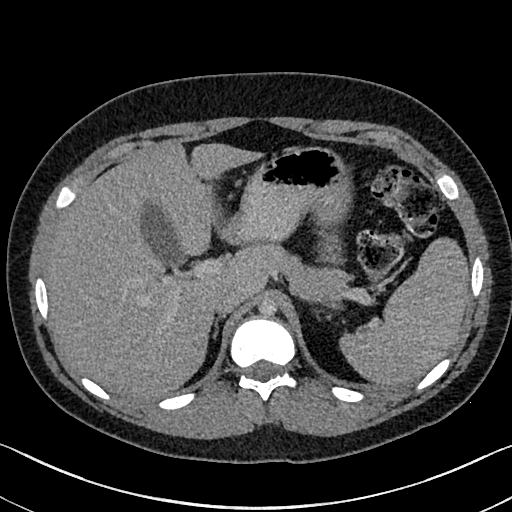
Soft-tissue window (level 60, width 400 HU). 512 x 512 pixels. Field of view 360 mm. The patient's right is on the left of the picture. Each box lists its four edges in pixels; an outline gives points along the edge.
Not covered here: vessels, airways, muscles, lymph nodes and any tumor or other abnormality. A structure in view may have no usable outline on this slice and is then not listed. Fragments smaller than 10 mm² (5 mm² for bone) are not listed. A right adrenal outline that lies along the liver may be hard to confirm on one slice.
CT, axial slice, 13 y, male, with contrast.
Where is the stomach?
Outline (312, 147) (325, 147) (339, 153) (350, 162) (355, 173) (354, 208) (346, 227) (346, 270) (313, 262) (314, 221) (308, 213) (284, 243) (253, 241) (238, 247) (224, 243) (220, 238) (238, 211) (252, 175) (273, 158).
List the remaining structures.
- Liver: outline (173, 143) (183, 145) (183, 158) (188, 165) (194, 149) (203, 144) (230, 145) (267, 154) (227, 173) (219, 189) (219, 198) (229, 215) (227, 224) (221, 234) (214, 225) (210, 227) (210, 247) (199, 255) (191, 256) (184, 252) (174, 224) (157, 201) (151, 198) (143, 201) (139, 230) (165, 272) (181, 280) (208, 280) (224, 268) (236, 252) (251, 243) (279, 244) (285, 253) (284, 263) (281, 270) (277, 268) (269, 274) (261, 291) (229, 313) (216, 311) (213, 314) (203, 361) (185, 383) (164, 393) (123, 396) (74, 373) (55, 343) (49, 307) (52, 241) (62, 212) (102, 175) (130, 158)
- Gallbladder: left=141, top=199, right=183, bottom=268
- Right adrenal gland: left=212, top=315, right=226, bottom=340
- Spinal canal: left=251, top=360, right=275, bottom=381
- Pancreas: outline (287, 250) (300, 257) (305, 264) (340, 270) (352, 275) (354, 280) (347, 288) (332, 293) (318, 303) (298, 299) (291, 294) (289, 282) (283, 274)
- Left adrenal gland: left=313, top=309, right=321, bottom=321
- Spleen: outline (441, 237) (450, 237) (457, 242) (469, 273) (465, 314) (454, 345) (439, 363) (413, 383) (385, 385) (366, 379) (347, 362) (340, 348) (340, 337) (380, 327) (385, 322) (383, 310) (394, 290) (415, 273) (425, 249)
- Large intestine: outline (377, 163) (395, 163) (415, 172) (440, 193) (445, 207) (434, 233) (427, 238) (419, 237) (411, 241) (398, 262) (379, 281) (372, 283) (357, 258) (358, 234) (374, 227) (396, 231) (402, 229) (398, 214) (372, 197) (368, 182) (357, 174) (358, 165)
- Bones: left=35, top=279, right=47, bottom=317; left=57, top=187, right=74, bottom=207; outline (84, 378) (88, 379) (100, 387) (108, 397) (103, 398) (92, 393) (82, 383) (82, 380); left=160, top=394, right=193, bottom=409; left=231, top=319, right=294, bottom=367; outline (284, 374) (287, 374) (295, 382) (294, 385) (278, 385) (271, 390) (266, 399) (263, 399) (255, 389) (243, 388) (239, 384) (242, 376) (248, 379) (252, 379) (254, 381) (265, 383) (277, 376) (281, 377); left=332, top=387, right=362, bottom=401; outline (444, 360) (448, 360) (448, 364) (443, 373) (430, 384) (419, 388) (418, 386) (423, 379); left=438, top=176, right=457, bottom=199; left=471, top=259, right=483, bottom=295
- Skin surface: outline (243, 72) (333, 74) (394, 88) (440, 116) (483, 167) (510, 225) (510, 329) (483, 381) (463, 404) (443, 419) (373, 449) (327, 461) (197, 461) (154, 453) (86, 425) (59, 407) (32, 376) (20, 351) (10, 313) (6, 252) (14, 211) (41, 159) (71, 126) (120, 94) (166, 80)